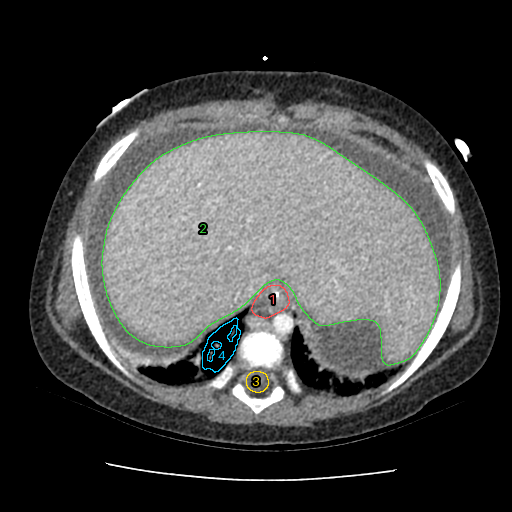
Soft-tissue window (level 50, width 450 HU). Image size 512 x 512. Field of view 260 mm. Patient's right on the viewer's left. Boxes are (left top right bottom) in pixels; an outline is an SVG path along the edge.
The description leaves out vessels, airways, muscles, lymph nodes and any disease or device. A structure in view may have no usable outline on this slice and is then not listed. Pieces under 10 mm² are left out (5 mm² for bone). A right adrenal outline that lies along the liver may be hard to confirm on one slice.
Axial CT, boy, 4 years old, IV contrast given.
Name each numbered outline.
1: esophagus
2: liver
3: spinal canal
4: right lung
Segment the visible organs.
- Liver: outline M248 131L292 132L314 138L378 179L415 212L437 260L440 291L431 327L410 358L385 364L381 357L380 329L372 320L318 325L302 310L290 288L278 279L265 284L244 305L209 325L185 345L164 347L146 344L129 334L119 322L106 295L101 260L108 223L123 194L151 162L173 148L206 136Z
- Right lung: outline M236 317L238 319L237 327L240 330V334L233 354L218 371L214 372L209 368L204 369L202 367V351L207 342L208 337L220 326Z
- Spinal canal: (246 371 268 392)
- Esophagus: (251 285 289 318)
- Skeleton: outline M76 237H79L82 244L88 286L101 330L110 350L126 373L118 367L101 348L84 317L76 293L71 263L73 243Z; outline M133 132H136L137 134L129 145L116 160L115 163L97 180L95 178V174L102 158L116 143Z; (211 367 231 387); outline M238 384L242 386L245 393L250 398L265 399L269 397L274 389L278 386L282 389L283 395L281 399L270 404L256 413L247 404L233 394L232 390Z; (241 332 282 367); (288 371 298 391); outline M458 266L460 274L459 292L457 295L455 307L443 333L420 365L402 382L389 390L388 389L390 386L401 377L412 364L430 334L443 306L451 277Z; outline M427 163L433 165L445 179L452 193L454 201L453 212H451L446 207L434 187V184L431 180L426 167Z
- Outer skin contour: outline M232 70L319 71L382 90L417 111L442 134L473 184L487 220L497 263L500 303L495 338L485 361L469 379L398 423L353 437L300 445L253 446L206 441L156 429L101 407L61 382L38 352L29 317L34 264L58 188L81 148L100 123L116 115L113 109L119 110L128 102L127 99L139 92L189 76Z